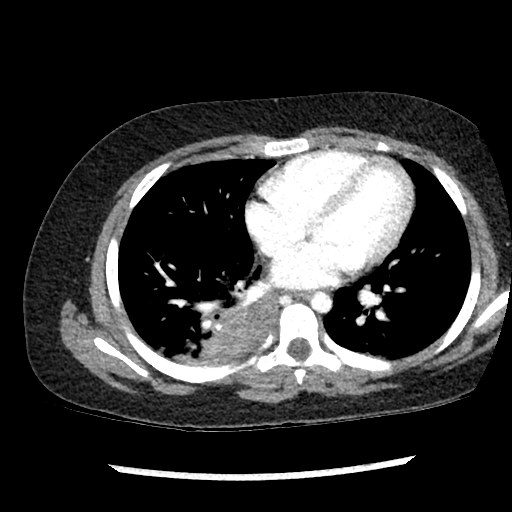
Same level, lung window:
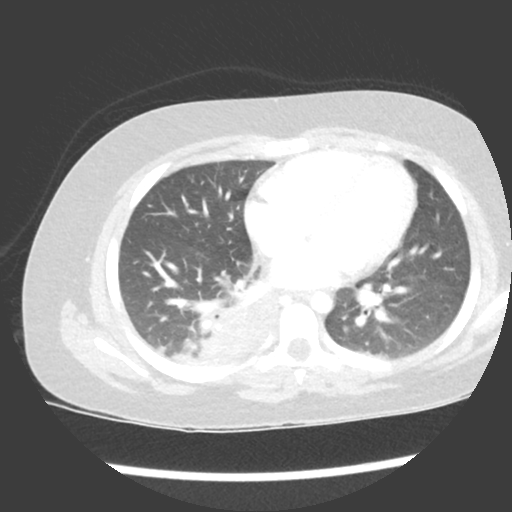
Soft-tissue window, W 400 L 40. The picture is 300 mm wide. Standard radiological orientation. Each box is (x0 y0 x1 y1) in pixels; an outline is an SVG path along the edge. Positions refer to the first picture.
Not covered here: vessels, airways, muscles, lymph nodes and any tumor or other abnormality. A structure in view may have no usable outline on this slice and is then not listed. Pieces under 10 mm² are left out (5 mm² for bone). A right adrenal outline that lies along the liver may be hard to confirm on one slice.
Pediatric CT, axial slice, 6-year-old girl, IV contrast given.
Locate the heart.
Outline M328 148L378 153L398 162L412 184L411 214L388 254L356 279L338 285L309 287L274 283L267 276L248 232L246 202L260 177L280 161L296 154Z.
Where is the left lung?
Outline M406 161L426 170L441 185L459 213L469 246V281L451 322L422 347L396 355L383 351L373 353L361 347L353 349L337 343L324 324L336 305L337 292L343 288L353 291L360 308L353 323L361 328L370 317L380 323L396 322L397 319L388 314L384 300L395 294H405L410 289L387 282L377 290L370 282L358 285L383 265L389 278L392 269L402 259L401 255L392 259L389 256L402 245L418 204V185L405 167Z with a hole M415 245L419 248L425 245L426 248L422 254L410 256L409 251Z with a hole M378 325L392 338L387 343L375 330Z.
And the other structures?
Right lung: outline M228 160H267L272 164L254 181L243 202V223L251 243L249 269L235 280L223 269L213 278L222 288L211 298H203L198 292L196 298L178 295L165 300L181 314L185 310L196 314L187 326L188 333L180 348L170 352L171 342L166 345L149 343L138 332L126 310L118 278L120 245L134 209L159 180L181 168Z with a hole M203 199L208 207L207 216L201 206Z with a hole M147 251L157 259L166 253L161 265L178 283L177 288H166L162 284L163 279L150 265Z with a hole M167 261L178 268L176 274L165 264Z with a hole M197 267L202 269L200 282L195 280Z
Spinal canal: (286 336 313 361)
Esophagus: (294 291 310 302)
Bones: outline M96 338H101L107 342L120 353L145 370L147 374L145 376L141 375L123 360L99 349L94 343V340Z; (106 240 119 306); outline M129 333L159 356L180 365H186L190 367L228 366L231 369L244 365L223 377L214 380L190 382L178 379L160 371L146 361L130 342L127 335Z; outline M163 164L168 165L161 175L138 201L131 207L130 202L132 195L139 183L147 174Z; (249 357 255 363); outline M293 304H302L312 311L317 322L318 343L325 352L336 354L324 341V335L342 348L386 362L389 367L384 370L372 371L343 362L338 369L333 371L320 364L308 366L304 362L311 354L312 348L305 338L295 337L289 341L286 353L298 362V365L277 364L264 371L260 370L257 366L258 360L273 352L279 345L282 312Z; (263 138 308 155); (263 335 272 347); (294 369 305 383); (377 142 388 150); outline M435 168H437L447 175L457 186L465 205V213H463L459 209L439 180L434 170Z; outline M475 272L479 274L480 285L477 299L472 312L460 332L446 346L437 350L444 342L446 335L464 304L473 273Z; outline M504 292L507 293L506 303L494 312L482 324L476 326L475 323L477 319L486 308Z
Skin surface: outline M359 91L406 94L453 110L475 127L495 168L510 213V300L485 367L466 395L426 409L332 423L179 429L135 423L79 407L53 394L39 380L28 359L24 334L22 298L28 260L40 225L60 186L75 165L101 139L131 119L179 104Z